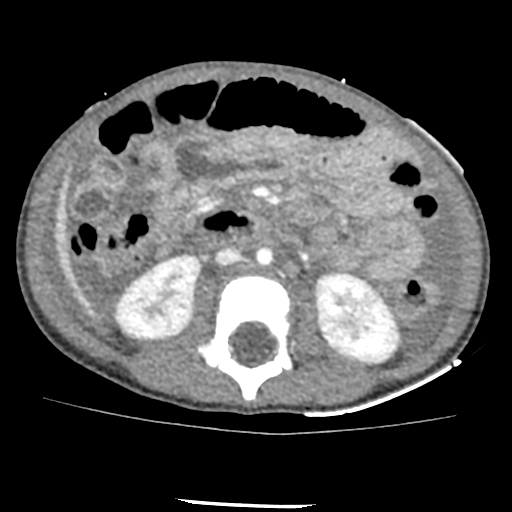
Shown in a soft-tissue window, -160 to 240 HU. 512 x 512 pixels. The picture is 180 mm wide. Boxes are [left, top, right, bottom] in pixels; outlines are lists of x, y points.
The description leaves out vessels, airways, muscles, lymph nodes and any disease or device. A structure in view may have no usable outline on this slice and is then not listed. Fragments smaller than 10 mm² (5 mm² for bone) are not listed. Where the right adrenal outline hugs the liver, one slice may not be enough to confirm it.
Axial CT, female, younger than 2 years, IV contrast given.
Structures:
- Liver: outline 65,175 67,175 68,177 68,191 65,214 67,252 74,279 80,291 89,303 93,311 92,313 88,312 83,307 71,290 62,270 55,245 56,211 60,188 63,177
- Duodenum: outline 222,205 241,208 266,220 271,229 269,240 265,242 230,243 209,251 197,247 193,241 193,235 198,221 207,212
- Small intestine: outline 246,74 288,78 329,94 397,133 428,162 439,188 441,213 435,222 423,229 425,248 421,263 395,286 389,298 359,274 319,270 304,250 278,240 272,220 285,192 284,184 278,179 201,196 193,212 191,248 155,262 152,259 166,244 167,236 157,218 144,209 133,209 104,222 91,222 84,218 73,223 70,221 70,194 90,152 92,132 101,119 134,98 173,84 with a hole 133,150 141,150 148,157 148,167 143,173 130,173 123,164 124,157
- Large intestine: outline 134,211 142,211 152,216 165,236 164,243 141,265 120,274 105,275 96,266 83,266 74,261 69,250 68,234 76,223 80,221 91,224 110,223; [126, 152, 146, 172]; [392, 274, 440, 320]
- Right kidney: outline 183,254 193,254 200,261 189,324 176,335 162,340 142,340 123,335 116,325 115,311 125,290 150,268
- Left kidney: outline 326,273 345,273 358,277 377,291 399,331 397,349 388,360 377,364 354,361 338,353 325,340 318,326 315,286 318,278
- Bones: outline 249,276 274,282 287,295 285,348 290,361 287,368 263,381 250,399 243,395 239,384 229,374 210,365 201,352 215,335 216,319 225,289 233,281 with a hole 248,320 263,322 279,342 276,356 254,368 244,367 234,361 228,345 231,332
- Skin surface: outline 208,62 296,70 335,80 409,118 436,138 454,157 483,218 489,249 489,279 475,330 462,354 444,373 394,399 347,415 304,417 203,412 130,391 72,360 42,332 24,299 15,257 22,203 42,157 74,121 103,100 154,74